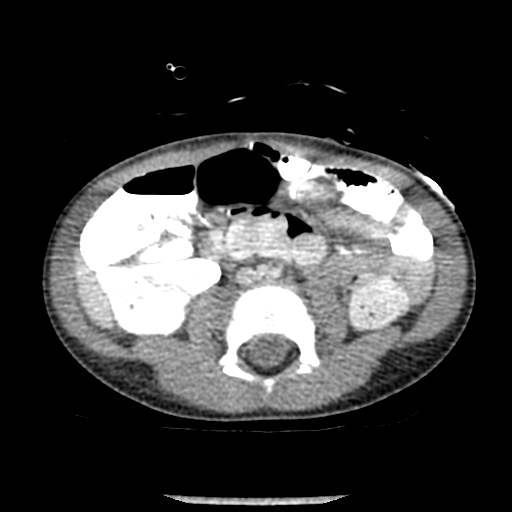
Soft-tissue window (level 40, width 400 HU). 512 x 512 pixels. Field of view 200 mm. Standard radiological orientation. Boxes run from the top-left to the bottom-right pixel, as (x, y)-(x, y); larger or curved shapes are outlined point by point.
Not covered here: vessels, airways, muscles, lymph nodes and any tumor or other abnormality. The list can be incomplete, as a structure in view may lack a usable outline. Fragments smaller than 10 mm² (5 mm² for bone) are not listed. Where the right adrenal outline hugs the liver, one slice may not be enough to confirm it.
Axial CT image, 3 y, male, with intravenous and oral contrast.
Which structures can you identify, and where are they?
Liver at outline (74, 247) (80, 254) (105, 296) (112, 321) (112, 327) (110, 329) (106, 329) (94, 323) (87, 316) (82, 307) (74, 273); 2.4 cm². Large intestine: outline (236, 146) (252, 149) (277, 167) (283, 183) (276, 206) (300, 214) (318, 226) (328, 240) (328, 254) (320, 262) (307, 266) (265, 257) (234, 261) (224, 248) (227, 217) (199, 202) (189, 215) (169, 217) (162, 234) (165, 238) (187, 239) (196, 257) (207, 258) (220, 267) (220, 279) (192, 298) (186, 321) (177, 332) (127, 333) (118, 324) (106, 292) (80, 251) (79, 238) (84, 224) (98, 206) (132, 175) (174, 163) (191, 161) (197, 164); outline (361, 271) (377, 271) (393, 276) (409, 299) (410, 306) (407, 314) (394, 323) (375, 331) (354, 329) (347, 318) (347, 293) (350, 278) (353, 274); 43.1 cm². The small intestine is at outline (199, 205) (225, 218) (226, 224) (222, 237) (222, 248) (227, 258) (236, 264) (237, 267) (234, 271) (226, 272) (220, 264) (211, 257) (196, 255) (194, 245) (189, 238) (181, 235) (166, 236) (164, 234) (166, 225) (171, 218) (188, 217) (198, 209); outline (253, 139) (268, 142) (315, 164) (354, 166) (392, 182) (419, 212) (432, 235) (437, 278) (429, 301) (415, 308) (401, 281) (384, 270) (366, 268) (353, 271) (347, 278) (345, 294) (339, 292) (330, 280) (323, 279) (320, 268) (330, 255) (330, 239) (312, 218) (278, 204) (286, 180) (272, 160) (250, 146); 24.7 cm². Bones at outline (266, 285) (290, 290) (301, 300) (314, 326) (313, 347) (319, 363) (316, 366) (311, 365) (309, 372) (298, 373) (296, 371) (301, 364) (299, 346) (282, 333) (264, 332) (254, 334) (235, 351) (236, 365) (254, 378) (248, 380) (228, 375) (223, 371) (220, 360) (229, 348) (227, 329) (233, 319) (236, 302) (247, 291); (266, 380)-(272, 390). Skin surface at outline (212, 134) (305, 134) (332, 138) (410, 166) (442, 190) (455, 208) (469, 238) (475, 266) (475, 292) (470, 315) (460, 337) (430, 372) (381, 401) (340, 415) (300, 421) (212, 423) (173, 417) (136, 403) (102, 383) (72, 357) (52, 327) (42, 288) (48, 239) (63, 208) (87, 182) (117, 163) (177, 140).